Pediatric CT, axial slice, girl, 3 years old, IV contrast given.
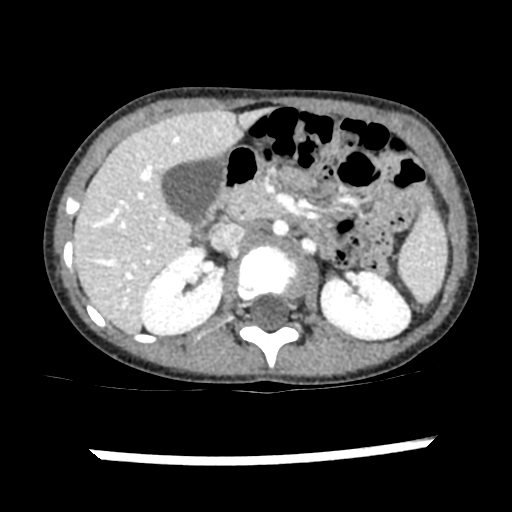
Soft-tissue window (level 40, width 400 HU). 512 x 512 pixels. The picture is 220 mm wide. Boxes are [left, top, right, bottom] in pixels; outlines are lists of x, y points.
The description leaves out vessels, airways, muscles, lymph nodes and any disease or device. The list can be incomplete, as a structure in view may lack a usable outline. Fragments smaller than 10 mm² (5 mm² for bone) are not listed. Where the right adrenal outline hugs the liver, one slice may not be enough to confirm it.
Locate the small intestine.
Outline 357,150 375,155 413,154 425,167 434,200 424,202 406,227 394,230 365,225 355,214 338,215 329,194 309,195 280,177 282,166 310,171; [313, 227, 335, 258].
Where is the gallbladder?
Outline 210,156 220,157 223,160 220,191 204,220 196,225 188,224 176,217 166,207 160,192 160,179 164,171 172,165.
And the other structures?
Spinal canal: [252, 295, 287, 329]
Liver: outline 269,107 274,107 258,117 224,151 177,161 161,172 158,183 161,202 173,217 190,228 190,244 163,265 148,282 140,302 139,330 129,333 115,325 86,293 74,258 73,240 78,212 101,165 122,140 162,120 195,112 241,114
Spleen: outline 427,203 435,207 443,225 447,256 439,288 427,302 421,303 416,300 403,280 399,271 398,257 402,245
Pancreas: [231, 180, 284, 219]
Duodenum: outline 239,145 249,146 256,150 259,160 259,170 252,180 231,192 228,219 218,225 208,239 202,240 197,236 195,231 207,219 213,206 218,201 224,182 228,154 231,149; [298, 219, 318, 233]
Large intestine: outline 283,106 381,123 408,148 402,153 352,149 310,169 287,163 267,163 246,131 261,117; outline 341,217 352,218 367,228 383,228 391,234 393,249 387,257 391,269 388,275 360,267 341,269 334,265 332,256 337,247 334,225
Right kidney: outline 195,247 203,250 203,258 183,285 181,293 186,294 205,279 216,275 221,281 221,290 215,309 202,322 185,331 174,334 150,331 142,320 143,299 148,286 170,262
Left kidney: outline 363,271 377,274 388,281 409,309 408,323 391,337 379,339 357,337 335,326 322,310 321,293 328,281 333,278 342,280 351,287 355,295 358,293 356,277
Bones: [63, 242, 72, 267]; [66, 198, 79, 213]; [87, 306, 104, 326]; [237, 249, 295, 299]; outline 248,326 256,326 269,334 276,332 283,327 289,327 293,328 298,333 298,336 295,340 283,344 278,349 275,361 273,365 270,366 264,352 256,344 245,340 240,335 240,330
Skin surface: outline 190,86 350,92 397,102 427,119 448,145 463,174 478,231 478,260 473,285 461,312 448,330 407,363 380,375 337,387 175,381 126,365 86,339 62,309 46,270 43,236 54,188 79,146 112,113 146,94